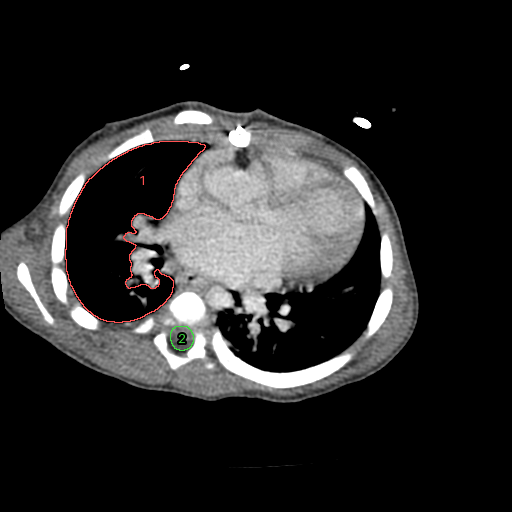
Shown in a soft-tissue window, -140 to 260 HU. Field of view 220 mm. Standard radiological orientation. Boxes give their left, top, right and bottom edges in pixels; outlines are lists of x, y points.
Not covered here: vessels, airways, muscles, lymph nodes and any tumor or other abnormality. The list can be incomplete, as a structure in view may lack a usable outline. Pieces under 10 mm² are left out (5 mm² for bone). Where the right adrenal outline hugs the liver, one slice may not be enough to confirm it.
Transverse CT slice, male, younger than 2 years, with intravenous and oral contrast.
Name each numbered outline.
1: right lung
2: spinal canal
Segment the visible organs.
Right lung at outline (159, 141) (198, 142) (205, 147) (180, 176) (171, 206) (162, 218) (138, 213) (132, 219) (131, 225) (136, 232) (128, 232) (123, 237) (136, 245) (129, 255) (132, 275) (125, 283) (129, 288) (140, 284) (154, 288) (159, 283) (154, 275) (158, 269) (173, 280) (172, 292) (162, 305) (140, 318) (106, 321) (88, 311) (70, 285) (65, 259) (68, 219) (85, 183) (100, 168) (128, 150). Heart: outline (214, 147) (300, 156) (325, 166) (347, 181) (362, 201) (364, 223) (346, 263) (323, 281) (293, 287) (284, 293) (244, 293) (180, 263) (160, 227) (175, 205) (185, 173) (200, 155). Spinal canal: left=170, top=326, right=193, bottom=350. Esophagus at left=178, top=270, right=201, bottom=288. Left lung: outline (368, 213) (375, 219) (379, 234) (380, 279) (377, 298) (361, 333) (339, 353) (292, 371) (262, 369) (237, 355) (217, 323) (219, 315) (228, 310) (241, 315) (247, 336) (254, 341) (263, 328) (275, 328) (282, 333) (291, 329) (294, 326) (288, 317) (291, 306) (283, 302) (272, 310) (266, 296) (311, 292) (336, 275) (354, 255) (362, 239). Bones: outline (21, 263) (23, 263) (27, 267) (31, 283) (35, 292) (40, 302) (53, 320) (51, 323) (45, 319) (34, 298) (19, 280) (17, 276) (17, 269); left=51, top=226, right=64, bottom=263; left=52, top=267, right=67, bottom=302; left=59, top=175, right=83, bottom=213; left=71, top=306, right=97, bottom=329; outline (146, 130) (148, 130) (151, 134) (151, 141) (140, 143) (112, 157) (109, 157) (109, 155) (114, 150) (126, 141) (135, 136) (138, 136); outline (162, 333) (165, 335) (166, 349) (171, 354) (181, 358) (186, 358) (188, 356) (187, 353) (194, 345) (196, 334) (200, 333) (205, 339) (205, 344) (203, 346) (205, 352) (204, 356) (195, 357) (174, 369) (172, 368) (166, 357) (154, 342) (154, 339) (159, 334); outline (184, 292) (193, 292) (196, 294) (203, 302) (205, 309) (203, 317) (191, 324) (179, 321) (170, 310) (170, 304) (172, 301); outline (216, 332) (220, 334) (227, 348) (234, 356) (246, 364) (265, 372) (296, 372) (347, 354) (350, 357) (336, 370) (312, 382) (292, 387) (272, 387) (229, 370) (220, 361) (213, 347) (212, 339); left=344, top=167, right=374, bottom=206; outline (387, 289) (389, 289) (392, 293) (392, 300) (389, 311) (379, 327) (373, 333) (368, 335) (369, 323) (378, 298); left=380, top=235, right=392, bottom=277. Skin surface: outline (186, 103) (202, 103) (238, 113) (260, 110) (312, 130) (356, 156) (379, 181) (397, 216) (417, 294) (413, 330) (404, 345) (382, 367) (356, 381) (295, 401) (271, 401) (229, 392) (211, 398) (197, 397) (143, 387) (85, 365) (29, 329) (8, 310) (0, 269) (1, 238) (5, 231) (40, 203) (68, 157) (107, 124).